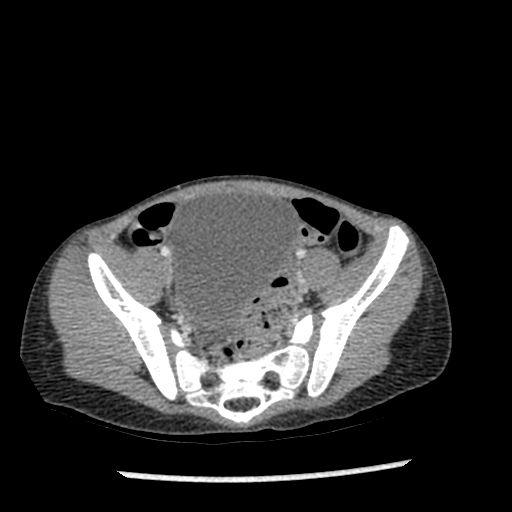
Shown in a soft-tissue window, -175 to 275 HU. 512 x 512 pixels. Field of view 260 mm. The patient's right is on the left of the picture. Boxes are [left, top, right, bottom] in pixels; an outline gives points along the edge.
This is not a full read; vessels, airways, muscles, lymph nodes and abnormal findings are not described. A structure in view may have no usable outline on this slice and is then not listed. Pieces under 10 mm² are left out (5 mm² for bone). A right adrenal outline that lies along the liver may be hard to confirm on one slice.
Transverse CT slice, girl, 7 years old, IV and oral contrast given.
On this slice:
- Small intestine: [128, 200, 179, 250]; 4.8 cm²
- Urinary bladder: outline 223,191 271,194 289,205 298,226 284,267 257,289 242,312 230,319 209,321 188,313 176,299 169,239 183,206 201,196; 32.8 cm²
- Large intestine: outline 291,265 296,270 297,283 293,317 285,334 277,343 258,355 226,363 218,362 213,354 215,347 236,332 242,314 259,290; outline 300,196 313,196 338,208 359,229 362,238 360,248 350,255 343,255 339,251 335,237 332,234 322,244 297,247 295,243 301,223 298,214 290,204 290,199; 17.5 cm²
- Bones: outline 91,253 99,255 122,287 159,318 159,331 177,389 173,399 165,396 158,388 128,331 97,292 88,265 88,257; [171, 330, 184, 346]; outline 309,314 312,317 312,333 305,343 295,344 306,351 308,366 299,384 292,389 293,395 290,398 273,402 246,422 234,421 212,407 194,405 188,400 186,396 189,392 181,388 178,380 176,355 179,351 184,350 199,362 204,362 207,369 201,379 201,386 206,392 213,391 221,384 218,369 257,360 292,346 294,344 290,340 296,324 with a hole 268,370 274,370 280,375 283,386 277,391 265,390 257,383 with a hole 242,395 256,396 260,404 246,412 231,412 223,407 226,399; outline 392,226 398,226 404,232 408,239 406,249 386,286 356,320 327,385 319,394 312,396 307,386 320,340 320,328 325,319 322,312 351,298 363,285 384,251
- Skin surface: outline 235,174 289,180 327,196 389,214 406,223 433,258 449,305 451,346 442,371 425,385 351,417 289,431 199,436 154,434 111,425 46,399 24,362 21,334 33,284 55,249 81,227 145,204 178,184 203,177